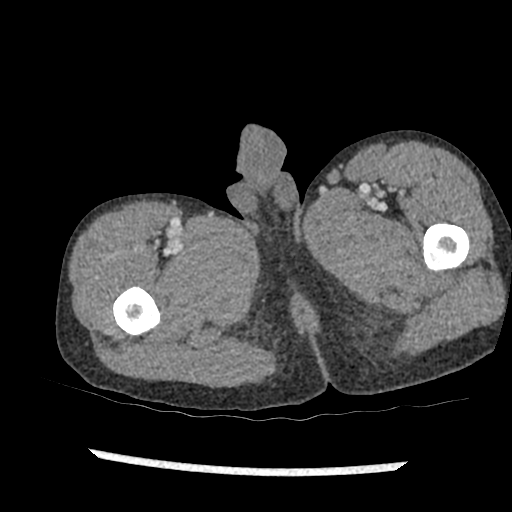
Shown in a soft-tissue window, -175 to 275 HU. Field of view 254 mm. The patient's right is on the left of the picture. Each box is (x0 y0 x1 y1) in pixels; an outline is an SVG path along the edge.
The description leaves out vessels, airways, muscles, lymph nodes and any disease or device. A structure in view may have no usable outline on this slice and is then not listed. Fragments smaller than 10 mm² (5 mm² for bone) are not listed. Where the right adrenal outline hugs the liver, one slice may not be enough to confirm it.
CT, axial slice, 9-year-old male, IV contrast given.
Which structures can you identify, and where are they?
Gonads (testes): (226 182 259 214); (272 172 297 210). The skeleton is at (113 287 160 334); (423 223 469 270). The outer skin contour is at outline M252 126L267 128L278 137L284 149L286 166L301 183L312 179L346 147L390 131L412 130L431 134L467 156L482 173L510 220V301L489 351L457 371L417 385L369 395L328 391L297 405L257 411H204L143 401L95 387L76 373L58 346L55 318L62 261L78 224L99 205L134 194H177L221 204L227 197L225 188L233 183L236 174L241 136Z.